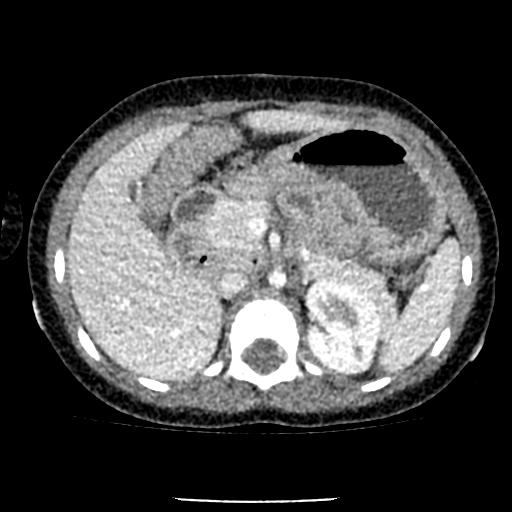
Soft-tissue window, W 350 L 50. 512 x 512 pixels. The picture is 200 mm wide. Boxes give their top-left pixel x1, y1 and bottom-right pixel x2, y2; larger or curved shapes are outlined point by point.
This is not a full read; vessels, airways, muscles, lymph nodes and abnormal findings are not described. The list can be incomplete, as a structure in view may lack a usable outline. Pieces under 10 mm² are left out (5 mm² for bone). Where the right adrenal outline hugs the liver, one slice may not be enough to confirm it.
CT, axial slice, girl, younger than 2 years, with intravenous contrast.
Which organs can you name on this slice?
Spinal canal, liver, gallbladder, spleen, stomach, pancreas, duodenum, small intestine, large intestine and left kidney.
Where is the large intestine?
Outline [211, 120, 235, 123, 243, 132, 245, 143, 202, 173, 191, 185, 176, 192, 169, 202, 166, 220, 162, 226, 150, 224, 142, 212, 142, 195, 151, 169, 172, 143, 198, 124]; x1=394 y1=266 x2=419 y2=292.
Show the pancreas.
Outline [225, 200, 271, 202, 271, 207, 267, 215, 253, 217, 245, 223, 247, 231, 260, 241, 256, 248, 223, 247, 215, 243, 210, 237, 208, 233, 208, 219, 210, 214, 219, 203]; outline [317, 252, 356, 261, 371, 268, 384, 279, 393, 297, 396, 315, 391, 328, 383, 339, 380, 337, 382, 325, 380, 311, 368, 294, 334, 279, 314, 279, 310, 276, 307, 260, 310, 255].
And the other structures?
Spinal canal: outline [258, 340, 272, 341, 276, 343, 281, 350, 281, 361, 279, 365, 272, 371, 259, 372, 252, 368, 248, 363, 246, 350, 252, 343]
Liver: outline [176, 122, 190, 125, 162, 150, 144, 175, 135, 173, 124, 180, 123, 193, 125, 201, 151, 233, 214, 292, 220, 306, 220, 330, 211, 358, 198, 373, 183, 379, 164, 380, 124, 368, 88, 332, 70, 290, 68, 250, 76, 205, 93, 175, 138, 137]; outline [252, 110, 296, 111, 323, 117, 352, 120, 354, 122, 308, 132, 260, 132, 250, 129, 239, 120, 239, 117, 242, 114]
Gallbladder: x1=125 y1=175 x2=140 y2=203
Spleen: outline [447, 239, 455, 240, 459, 248, 457, 289, 451, 313, 438, 336, 420, 356, 405, 367, 387, 371, 379, 363, 380, 352, 418, 289, 436, 251]
Stomach: outline [349, 126, 376, 128, 402, 141, 438, 186, 447, 205, 446, 214, 439, 238, 428, 253, 392, 262, 383, 260, 364, 223, 344, 196, 332, 187, 293, 183, 268, 198, 239, 198, 223, 191, 223, 185, 230, 177, 270, 151, 314, 134]
Duodenum: outline [196, 185, 213, 186, 222, 193, 222, 197, 211, 208, 206, 219, 205, 230, 209, 239, 225, 249, 265, 250, 269, 257, 265, 269, 256, 272, 226, 270, 216, 281, 211, 282, 199, 276, 168, 248, 166, 235, 175, 226, 169, 216, 170, 206, 180, 192]; outline [299, 185, 311, 187, 318, 199, 322, 225, 322, 239, 319, 245, 312, 248, 306, 247, 297, 241, 292, 232, 290, 219, 281, 212, 276, 201, 276, 197, 282, 191]
Small intestine: outline [313, 185, 323, 186, 336, 191, 352, 211, 365, 238, 367, 252, 365, 259, 354, 255, 333, 253, 324, 248, 322, 207, 319, 196, 312, 187]
Left kidney: outline [318, 280, 336, 281, 357, 290, 369, 297, 377, 308, 380, 317, 379, 333, 372, 363, 365, 371, 356, 374, 334, 371, 325, 366, 308, 346, 306, 332, 309, 317, 305, 297, 310, 286]
Bones: x1=54 y1=250 x2=64 y2=281; x1=78 y1=328 x2=99 y2=359; x1=139 y1=377 x2=168 y2=391; x1=204 y1=362 x2=221 y2=376; outline [254, 300, 265, 300, 286, 308, 292, 315, 298, 335, 295, 363, 301, 375, 296, 375, 291, 380, 280, 381, 266, 389, 228, 373, 232, 361, 229, 337, 232, 324, 238, 312] with a hole [257, 337, 274, 339, 288, 355, 283, 364, 266, 376, 257, 374, 240, 359, 243, 349]; x1=305 y1=362 x2=321 y2=374; x1=362 y1=377 x2=390 y2=391; x1=431 y1=328 x2=450 y2=355; x1=461 y1=256 x2=472 y2=285
Skin surface: outline [237, 73, 338, 77, 389, 90, 427, 115, 453, 142, 481, 182, 493, 211, 498, 237, 495, 294, 489, 326, 475, 357, 423, 404, 383, 419, 328, 427, 250, 425, 206, 432, 175, 430, 131, 417, 105, 404, 70, 372, 42, 331, 34, 312, 24, 264, 15, 256, 1, 257, 1, 210, 28, 201, 74, 140, 127, 96, 175, 78]